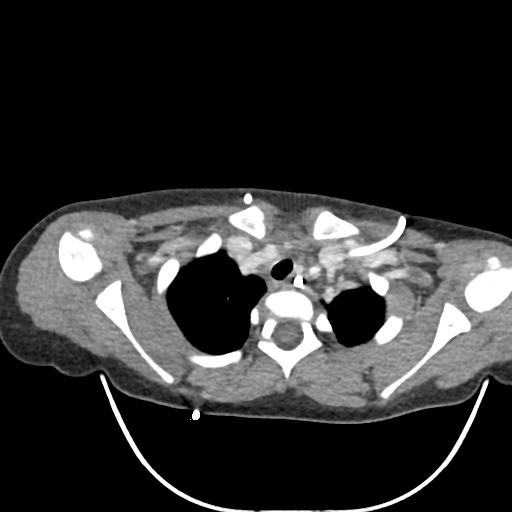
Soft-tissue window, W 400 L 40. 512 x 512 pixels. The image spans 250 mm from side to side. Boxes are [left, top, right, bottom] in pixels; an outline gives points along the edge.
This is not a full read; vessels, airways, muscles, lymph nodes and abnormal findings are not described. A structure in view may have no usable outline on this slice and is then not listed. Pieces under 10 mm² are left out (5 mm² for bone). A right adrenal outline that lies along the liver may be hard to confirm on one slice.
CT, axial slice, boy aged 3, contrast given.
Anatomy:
Spinal canal at [276, 321, 300, 348]. Right lung: outline 219,252 234,263 242,276 260,278 265,290 249,310 247,336 240,346 224,353 211,353 196,346 186,336 168,305 168,289 185,267. Left lung: outline 362,287 369,287 382,298 384,304 383,321 372,336 365,341 354,345 346,345 339,341 332,327 328,318 327,306 342,292. Esophagus at [283, 272, 312, 291]. The bones are at [59, 230, 101, 280]; outline 114,282 119,283 123,309 127,325 133,339 141,350 158,367 171,377 169,381 162,377 142,355 134,343 98,306 96,302 98,296; [158, 259, 178, 290]; [194, 352, 239, 367]; [198, 235, 221, 254]; [230, 207, 263, 237]; [252, 311, 257, 321]; outline 288,291 302,294 309,301 311,305 311,316 308,323 319,345 300,358 289,372 285,373 280,364 263,351 259,344 265,339 262,331 265,323 270,319 275,323 267,338 270,342 285,351 292,350 301,343 304,336 302,328 303,321 299,317 278,315 266,303 270,295; [314, 212, 356, 239]; [316, 315, 330, 330]; [369, 274, 387, 294]; outline 392,316 398,318 401,321 401,326 397,333 391,339 381,343 376,338 377,333 388,319; outline 447,304 450,304 464,315 469,323 469,328 450,338 412,373 404,378 387,396 384,396 383,392 386,388 411,371 428,353 434,341 444,307; [465, 258, 511, 311]. Skin surface at outline 164,188 271,188 324,194 509,236 510,385 488,377 481,382 474,396 463,404 423,409 368,423 230,417 207,415 197,409 183,411 132,399 99,371 87,377 67,375 22,361 1,348 1,260 37,222 75,202.